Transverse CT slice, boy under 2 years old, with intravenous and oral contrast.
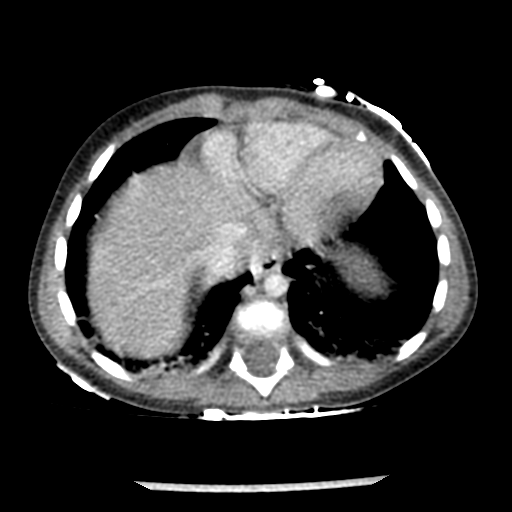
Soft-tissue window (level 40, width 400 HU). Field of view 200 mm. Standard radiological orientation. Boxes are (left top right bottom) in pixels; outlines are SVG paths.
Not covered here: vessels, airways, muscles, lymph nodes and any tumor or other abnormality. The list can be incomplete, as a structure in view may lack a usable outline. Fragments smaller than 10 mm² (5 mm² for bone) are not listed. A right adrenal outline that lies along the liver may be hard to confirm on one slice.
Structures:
Spinal canal: (243 338 278 375)
Right lung: outline M188 118H207L214 122L195 133L174 157L138 170L133 169L93 214L80 246L84 301V311L82 310L70 291L67 266L72 230L85 197L111 158L126 143L156 126Z; outline M242 276H248L249 280L239 289L237 293V301L219 338L212 345H207L201 341L197 346H192L194 332L198 327L204 326L201 320L200 310L207 301L210 292L214 288L236 280Z
Left lung: outline M386 162L394 166L423 206L435 239L437 280L427 316L413 334L379 350L371 345L363 349L339 345L329 339L320 326L315 328L313 337H307L296 330L290 319L288 293L298 280L309 281L321 295L336 291L367 304L386 302L398 291L399 275L376 250L352 233L384 184Z
Heart: outline M274 120L312 122L372 147L381 161V179L373 196L359 209L341 212L312 195L288 191L251 193L235 189L204 169L200 150L210 132L229 124Z
Esophagus: (255 253 281 276)
Liver: outline M163 165L198 169L223 186L243 194L281 193L314 198L330 208L339 223L333 231L309 243L268 247L253 252L246 249L248 227L243 222L228 221L218 225L208 234L195 268L181 343L159 357H130L110 347L94 325L88 302V267L98 228L111 197L133 175Z
Spleen: (337 248 384 294)
Bones: (54 236 66 270); (57 289 75 325); (66 195 81 226); (89 145 113 180); (92 352 129 380); outline M283 347L285 348L291 358L293 365L274 384L266 395L261 394L251 383L238 375L230 367V363L232 361L234 353L237 351L246 366V371L249 374L257 378L269 377L273 375L277 370L276 364L280 357V351Z; (238 301 283 333); (301 343 329 365); (357 132 365 140); outline M393 155L400 160L411 174L417 184L416 188L414 189L411 187L403 178L391 157Z; (397 332 425 359); (426 199 441 227); (433 280 447 311); (437 235 450 264)
Skin surface: outline M194 86L304 88L320 96L366 107L388 122L411 145L436 176L454 206L467 235L477 273V302L471 321L460 339L442 357L406 381L353 409L319 406L299 412L231 414L209 408L191 417L168 415L106 397L59 366L32 322L28 281L38 236L64 171L84 141L113 114L155 94Z